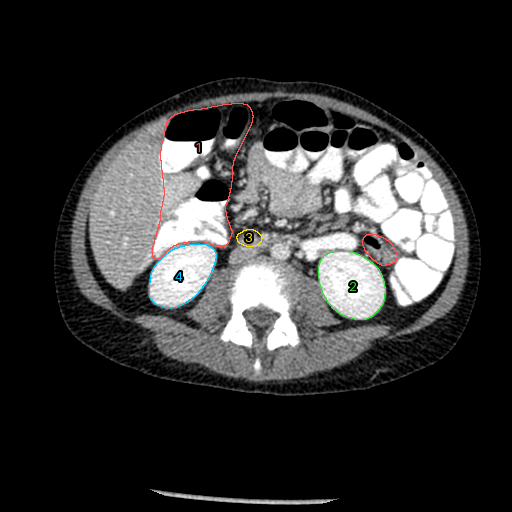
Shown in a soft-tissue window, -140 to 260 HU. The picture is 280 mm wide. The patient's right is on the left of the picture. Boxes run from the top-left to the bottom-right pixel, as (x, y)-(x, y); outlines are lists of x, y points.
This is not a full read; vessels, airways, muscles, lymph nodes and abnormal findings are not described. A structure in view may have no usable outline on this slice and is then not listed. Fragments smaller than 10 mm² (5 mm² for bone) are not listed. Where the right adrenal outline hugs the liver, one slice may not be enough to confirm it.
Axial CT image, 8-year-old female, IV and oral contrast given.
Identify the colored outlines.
1: large intestine
2: left kidney
3: duodenum
4: right kidney
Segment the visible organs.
The liver is at outline (163, 118) (165, 125) (158, 152) (161, 178) (159, 224) (151, 241) (148, 260) (128, 283) (119, 286) (106, 277) (94, 250) (92, 203) (100, 182) (119, 152). The duodenum is at (236, 229)-(262, 246). Small intestine at outline (288, 97) (334, 108) (394, 133) (417, 153) (434, 176) (449, 206) (454, 248) (442, 278) (419, 301) (408, 306) (400, 306) (394, 301) (388, 275) (401, 253) (386, 235) (377, 230) (362, 232) (353, 249) (335, 247) (319, 252) (315, 259) (300, 258) (298, 246) (302, 241) (344, 228) (323, 190) (322, 203) (317, 209) (291, 218) (259, 204) (248, 205) (242, 200) (250, 146) (268, 127) (271, 106). Large intestine at outline (231, 103) (247, 104) (253, 117) (232, 166) (231, 188) (225, 205) (232, 230) (229, 241) (221, 247) (203, 241) (179, 243) (154, 259) (152, 246) (164, 195) (160, 150) (166, 122) (180, 112); (362, 234)-(397, 265). The right kidney is at outline (189, 244) (206, 244) (212, 247) (216, 253) (215, 262) (207, 281) (194, 297) (177, 307) (170, 308) (155, 304) (149, 297) (150, 274) (153, 267) (170, 250). Left kidney: outline (333, 251) (354, 252) (372, 262) (379, 269) (385, 286) (384, 300) (372, 316) (366, 319) (347, 317) (337, 312) (327, 302) (319, 284) (318, 265) (323, 255). Bones: outline (253, 265) (256, 267) (272, 266) (271, 270) (278, 274) (275, 282) (280, 286) (279, 294) (287, 301) (288, 317) (295, 326) (298, 340) (295, 345) (292, 346) (288, 343) (273, 349) (268, 348) (267, 338) (274, 328) (276, 320) (282, 314) (262, 303) (246, 308) (241, 313) (252, 336) (250, 345) (237, 344) (221, 338) (232, 318) (231, 297) (235, 291) (233, 288) (237, 277) (244, 267). Skin surface at outline (237, 77) (318, 82) (353, 92) (409, 125) (452, 168) (475, 216) (480, 271) (469, 320) (454, 346) (438, 361) (400, 379) (366, 389) (315, 395) (272, 395) (147, 375) (103, 357) (71, 333) (56, 296) (54, 246) (64, 202) (80, 170) (106, 138) (142, 111) (194, 86).